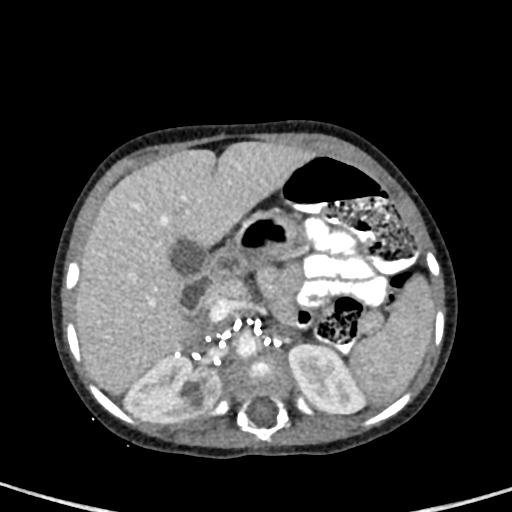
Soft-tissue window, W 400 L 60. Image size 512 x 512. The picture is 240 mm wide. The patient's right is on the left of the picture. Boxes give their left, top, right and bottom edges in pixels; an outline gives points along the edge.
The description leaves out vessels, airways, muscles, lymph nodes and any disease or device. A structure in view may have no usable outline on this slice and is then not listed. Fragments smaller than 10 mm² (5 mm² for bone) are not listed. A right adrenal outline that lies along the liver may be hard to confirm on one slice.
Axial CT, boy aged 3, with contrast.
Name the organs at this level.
Spinal canal, liver, gallbladder, spleen, stomach, pancreas, duodenum, small intestine, large intestine, right kidney and left kidney.
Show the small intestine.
Outline (309, 217) (318, 217) (330, 226) (355, 236) (366, 262) (387, 279) (387, 286) (382, 301) (375, 307) (368, 307) (363, 299) (349, 292) (335, 295) (317, 314) (311, 327) (303, 330) (295, 325) (296, 304) (284, 298) (269, 308) (254, 275) (257, 270) (303, 247) (306, 235) (302, 223).
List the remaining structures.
Spinal canal: outline (257, 398) (266, 398) (275, 404) (276, 416) (273, 425) (268, 427) (260, 426) (247, 415) (248, 406) (252, 401)
Liver: outline (244, 142) (276, 143) (312, 154) (295, 165) (272, 192) (244, 212) (210, 247) (203, 246) (185, 232) (169, 243) (165, 260) (179, 281) (176, 303) (197, 326) (197, 340) (190, 347) (163, 355) (120, 393) (107, 391) (91, 378) (84, 366) (76, 322) (82, 259) (102, 205) (124, 178) (165, 156) (186, 150) (208, 150) (219, 158) (231, 145)
Gallbladder: outline (183, 234) (192, 238) (206, 251) (206, 261) (203, 268) (192, 277) (183, 277) (177, 275) (172, 270) (168, 261) (168, 250) (171, 244)
Spleen: outline (415, 278) (425, 282) (432, 298) (433, 327) (429, 345) (415, 375) (401, 395) (388, 403) (376, 404) (366, 397) (355, 380) (350, 369) (350, 356) (367, 337) (360, 330) (365, 314) (376, 310) (387, 319) (401, 303) (407, 285)
Stomach: outline (260, 210) (292, 217) (303, 232) (303, 244) (295, 251) (282, 254) (273, 262) (242, 275) (221, 277) (214, 273) (210, 268) (212, 255) (234, 237) (250, 216)
Pancreas: outline (231, 279) (237, 279) (242, 282) (247, 289) (250, 298) (248, 300) (234, 297) (218, 297) (213, 302) (211, 307) (207, 309) (204, 303) (206, 298) (219, 285)
Duodenum: outline (204, 270) (214, 275) (219, 280) (219, 283) (205, 296) (199, 310) (191, 315) (188, 314) (178, 304) (180, 284) (185, 280) (195, 278); outline (283, 300) (289, 301) (295, 306) (294, 320) (291, 325) (280, 321) (271, 312) (272, 308) (278, 302)
Large intestine: outline (319, 154) (351, 162) (381, 182) (419, 240) (421, 258) (417, 270) (405, 285) (398, 302) (389, 310) (384, 308) (389, 279) (368, 262) (358, 238) (318, 215) (291, 209) (282, 201) (281, 187) (290, 172); outline (343, 294) (349, 294) (363, 301) (365, 304) (365, 310) (358, 325) (359, 338) (346, 355) (322, 343) (313, 333) (316, 320) (320, 313) (335, 297)
Right kidney: outline (166, 356) (182, 357) (191, 363) (192, 370) (182, 392) (189, 397) (192, 404) (202, 403) (199, 381) (207, 371) (214, 372) (220, 377) (219, 395) (207, 410) (181, 421) (159, 423) (136, 417) (124, 406) (126, 393) (139, 378)
Left kidney: outline (300, 344) (318, 344) (339, 356) (364, 398) (365, 404) (361, 409) (348, 414) (331, 414) (320, 410) (305, 398) (292, 375) (288, 361) (289, 351)
Bones: left=66, top=263, right=79, bottom=288; left=67, top=324, right=79, bottom=360; outline (91, 386) (96, 388) (131, 421) (130, 422) (122, 419) (102, 405) (93, 394) (90, 387); left=213, top=401, right=227, bottom=413; outline (278, 402) (282, 404) (282, 407) (287, 416) (287, 420) (280, 428) (273, 432) (268, 439) (261, 439) (254, 433) (243, 430) (242, 427) (238, 424) (238, 414) (242, 410) (247, 418) (247, 424) (250, 427) (254, 427) (257, 429) (264, 428) (267, 430) (273, 428) (278, 422) (277, 416) (280, 410); left=252, top=362, right=268, bottom=375; left=298, top=398, right=311, bottom=413; outline (405, 395) (408, 395) (407, 401) (396, 412) (376, 422) (368, 424) (366, 423) (368, 420) (381, 413); left=427, top=253, right=438, bottom=274; left=435, top=312, right=443, bottom=343
Skin surface: outline (278, 120) (326, 122) (361, 136) (396, 166) (429, 210) (447, 247) (457, 293) (455, 333) (441, 376) (425, 403) (406, 422) (376, 439) (338, 453) (208, 459) (168, 454) (132, 444) (109, 430) (89, 411) (68, 378) (56, 348) (51, 317) (51, 279) (56, 251) (70, 211) (100, 163) (115, 149) (138, 136) (179, 126)